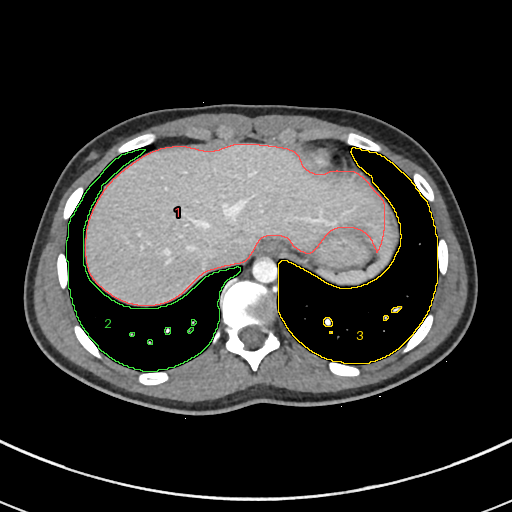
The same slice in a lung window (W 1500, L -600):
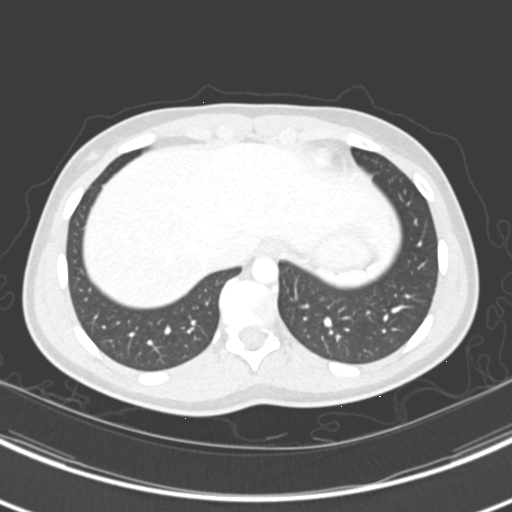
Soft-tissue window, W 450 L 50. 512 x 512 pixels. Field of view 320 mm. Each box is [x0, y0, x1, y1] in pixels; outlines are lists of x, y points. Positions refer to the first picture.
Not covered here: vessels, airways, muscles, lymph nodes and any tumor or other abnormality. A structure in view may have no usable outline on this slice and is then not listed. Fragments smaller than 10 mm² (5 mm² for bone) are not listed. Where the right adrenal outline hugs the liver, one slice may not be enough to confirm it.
Axial CT image, girl, 16 years old, with contrast.
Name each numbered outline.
1: liver
2: right lung
3: left lung
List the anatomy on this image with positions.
Right lung: outline 138,149 145,150 101,186 87,216 83,229 83,264 89,279 105,295 124,306 157,308 181,298 213,272 240,267 240,271 228,279 219,292 219,321 209,344 187,361 157,371 128,367 101,351 80,324 68,288 66,240 70,217 103,170 121,154
Right breast: [84, 150, 100, 161]
Liver: outline 233,144 287,148 294,151 302,165 315,174 337,170 354,171 362,176 384,203 384,230 377,252 370,238 353,227 331,230 310,253 300,251 286,237 267,235 258,241 245,261 204,272 181,294 164,303 127,303 99,286 86,263 86,229 97,200 112,179 142,156 160,148 186,146 213,151
Spinal canal: outline 250,326 258,327 263,330 264,341 261,346 248,347 241,340 241,330
Esophagus: [258, 244, 277, 257]
Left lung: outline 352,147 384,156 411,180 427,201 437,236 437,283 427,314 398,349 369,363 332,361 312,352 292,335 278,312 278,263 281,260 287,260 329,284 350,288 379,276 398,250 401,235 396,213 372,182 371,176 357,165 350,152
Heart: outline 316,141 327,142 335,146 341,152 345,160 346,167 344,169 329,169 324,172 315,172 308,169 304,165 302,160 301,147 303,144 307,142
Stomach: outline 341,228 354,229 367,236 373,247 373,256 371,260 361,269 334,270 322,265 313,265 309,261 308,255 317,249 329,233
Spleen: outline 386,204 389,206 394,215 398,229 398,240 391,258 385,267 371,279 352,286 336,285 321,277 314,270 315,268 322,267 332,271 363,270 371,263 381,248 384,239 386,227
Skeleton: outline 60,254 62,254 65,258 67,270 67,280 64,287 60,285 57,273 57,259; outline 80,187 82,189 82,193 77,204 70,215 67,218 64,218 63,212 67,200; outline 76,326 78,326 83,331 96,347 100,356 99,357 90,353 80,343 74,331 74,328; outline 146,134 151,134 153,136 153,139 149,143 127,151 119,151 119,148 125,143; outline 156,372 164,372 167,375 167,379 159,384 154,385 146,385 139,380 139,377 142,374; outline 243,281 259,284 266,289 266,292 260,295 255,303 249,304 245,310 249,315 258,320 259,323 245,325 238,330 237,336 244,345 243,349 246,351 258,350 264,345 270,333 279,342 277,348 268,352 260,360 255,370 252,369 245,358 237,353 231,352 226,347 229,339 227,331 229,326 223,318 222,300 238,282; outline 332,362 354,367 358,370 359,373 355,376 339,376 330,369 329,365; outline 351,133 361,136 373,142 379,147 379,149 367,149 349,143 348,136; outline 430,315 432,317 432,323 426,335 419,343 411,349 404,351 410,339 426,318; outline 415,174 420,175 431,188 433,192 432,200 428,199 417,187 414,181; outline 441,240 445,242 448,252 448,262 445,273 441,272 438,259 438,246
Outer skin contour: outline 216,104 278,104 360,112 399,129 433,159 449,184 463,216 477,271 477,297 471,321 457,344 442,359 395,387 352,401 316,406 259,403 224,413 188,415 145,407 104,393 62,370 43,352 26,321 24,280 42,214 67,164 91,140 125,120 155,110